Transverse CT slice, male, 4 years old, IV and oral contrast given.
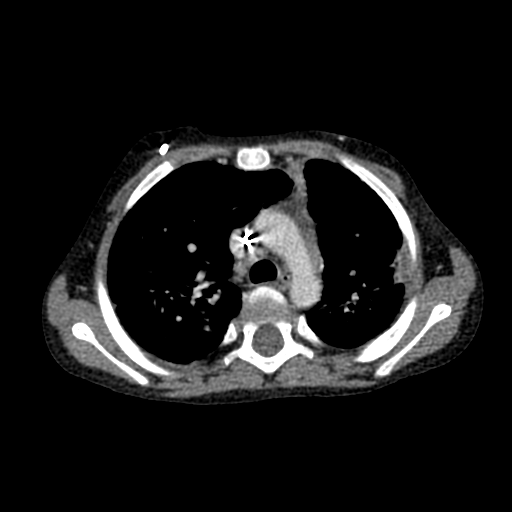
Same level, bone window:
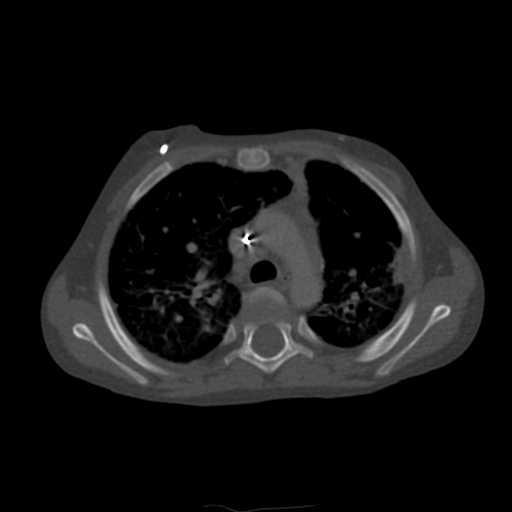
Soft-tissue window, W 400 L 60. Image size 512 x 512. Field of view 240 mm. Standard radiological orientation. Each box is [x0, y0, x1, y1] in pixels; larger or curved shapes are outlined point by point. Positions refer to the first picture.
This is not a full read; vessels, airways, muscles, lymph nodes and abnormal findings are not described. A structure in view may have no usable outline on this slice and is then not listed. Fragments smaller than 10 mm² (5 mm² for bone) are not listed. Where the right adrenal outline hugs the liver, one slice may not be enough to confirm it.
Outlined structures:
[{"structure": "vertebral canal", "location": ["outline 263,325 270,325 275,327 280,333 282,339 281,348 270,356 262,355 252,347 254,334"]},
{"structure": "right lung", "location": ["outline 197,162 212,162 244,173 275,170 287,177 291,187 286,195 270,203 262,201 250,219 229,231 226,242 231,266 223,277 210,276 214,263 201,257 200,266 182,284 184,289 149,287 146,290 152,295 149,309 161,316 167,306 181,298 197,313 198,335 211,335 223,330 219,342 206,353 188,361 174,361 145,347 124,324 118,304 110,294 110,252 128,213 140,200 173,172 with a hole 189,241 198,244 198,254 186,251 185,245", "outline 224,282 233,285 239,294 239,308 237,312 235,314 232,314 226,322 215,318 211,309 211,307 216,308 220,306 224,301 226,287"]},
{"structure": "left lung", "location": ["outline 313,160 340,166 372,190 391,213 401,237 399,244 393,247 393,256 386,268 391,273 391,284 401,291 399,306 383,328 350,347 325,341 309,324 311,316 336,315 337,312 348,322 346,315 354,315 361,300 357,291 352,291 338,303 327,303 322,299 326,286 326,263 320,245 319,222 309,208 310,195 305,174 307,164 with a hole 363,281 369,288 378,286 380,290 364,293 360,287"]},
{"structure": "thymus", "location": ["[286, 162, 306, 194]"]},
{"structure": "esophagus", "location": ["[278, 273, 291, 289]"]},
{"structure": "bone", "location": ["outline 79,322 84,323 91,330 97,342 109,354 143,376 147,382 143,384 140,383 114,363 91,342 76,337 72,332 72,327", "outline 100,283 105,290 113,313 125,334 149,362 167,372 166,374 151,371 135,362 114,339 108,329 102,314 98,296 98,288", "outline 164,162 168,162 172,169 157,180 128,207 128,201 136,188 151,172", "outline 278,322 288,323 291,326 289,335 292,340 311,351 311,357 299,352 286,359 273,371 268,372 237,355 234,355 227,363 224,361 225,358 229,358 234,351 238,350 242,346 245,338 243,331 244,326 249,323 256,327 252,335 252,349 263,357 268,358 274,356 284,346 282,333 276,324", "[224, 324, 236, 342]", "outline 245,148 261,148 265,150 269,158 268,163 261,168 241,167 238,164 238,153 240,150 243,150", "[269, 290, 283, 302]", "[298, 316, 317, 341]", "outline 345,159 348,160 351,164 356,164 367,170 394,195 404,210 411,225 415,244 414,257 412,256 408,240 391,209 380,195 368,183 343,162 343,160", "outline 412,301 415,302 413,315 409,325 399,340 384,354 372,360 358,360 357,359 364,350 373,341 387,331 399,319 407,306", "outline 441,303 450,307 451,310 449,314 446,317 432,324 420,338 392,365 387,373 382,375 378,374 377,371 380,367 401,351 422,330 428,321 434,307"]},
{"structure": "body surface (skin)", "location": ["outline 178,127 192,127 221,135 320,130 365,140 391,154 408,172 433,211 468,250 479,270 483,289 482,310 468,345 439,367 366,393 286,397 221,405 134,397 82,379 63,368 48,348 42,328 46,288 128,150 147,134"]}]